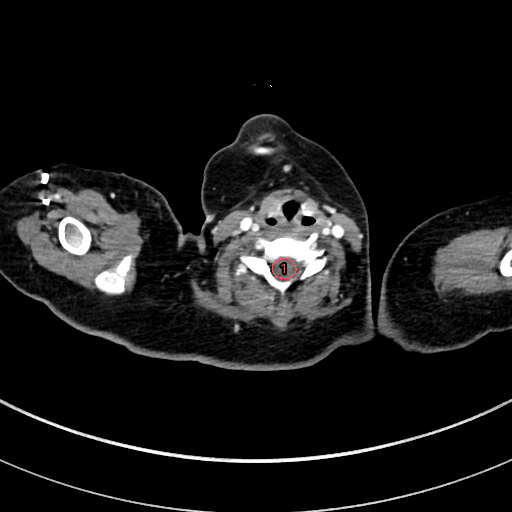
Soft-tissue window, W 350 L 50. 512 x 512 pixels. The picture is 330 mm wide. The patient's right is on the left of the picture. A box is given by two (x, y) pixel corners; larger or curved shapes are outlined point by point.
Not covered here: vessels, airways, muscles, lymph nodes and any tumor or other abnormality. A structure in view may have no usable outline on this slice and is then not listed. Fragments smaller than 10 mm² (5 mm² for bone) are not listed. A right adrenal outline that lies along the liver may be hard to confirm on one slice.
Axial CT image, 13-year-old boy, contrast given.
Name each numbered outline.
1: spinal canal
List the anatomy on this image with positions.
Spinal canal: (272, 258)-(296, 278). Bones: (59, 217)-(90, 254); outline (127, 256) (130, 256) (130, 263) (123, 277) (123, 290) (119, 292) (112, 292) (99, 287) (96, 283) (96, 278) (106, 271) (110, 273) (115, 272) (123, 259); outline (242, 257) (254, 257) (264, 259) (271, 275) (279, 282) (288, 282) (288, 285) (283, 291) (272, 285) (262, 273) (258, 273) (252, 270) (242, 260); outline (314, 233) (317, 236) (309, 247) (312, 247) (315, 251) (318, 252) (322, 251) (320, 255) (317, 255) (315, 257) (316, 260) (325, 260) (323, 267) (319, 271) (304, 278) (302, 278) (301, 276) (307, 264) (303, 259) (298, 260) (289, 255) (280, 255) (276, 258) (270, 258) (266, 255) (265, 248) (263, 246) (257, 246) (260, 244) (260, 240) (271, 242) (278, 238) (291, 238) (297, 241) (304, 242); (500, 250)-(510, 276). Skin surface: outline (259, 115) (283, 119) (330, 152) (346, 170) (365, 205) (370, 262) (377, 274) (401, 241) (428, 218) (455, 206) (510, 192) (510, 330) (487, 335) (459, 349) (436, 353) (410, 351) (378, 336) (342, 347) (307, 367) (276, 371) (234, 370) (134, 353) (70, 326) (42, 303) (1, 277) (1, 186) (29, 172) (57, 164) (117, 172) (155, 188) (179, 221) (193, 229) (202, 220) (201, 186) (208, 161) (234, 138) (248, 120).